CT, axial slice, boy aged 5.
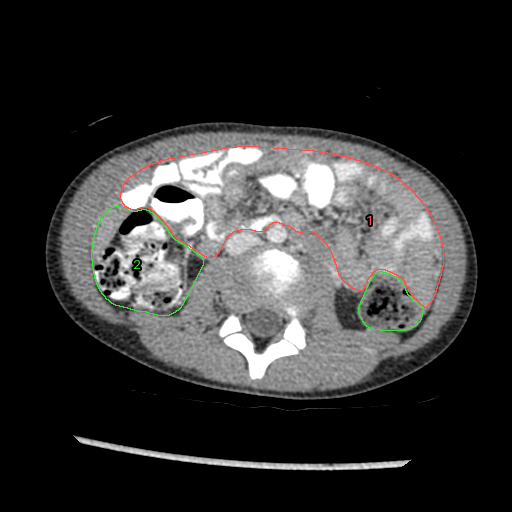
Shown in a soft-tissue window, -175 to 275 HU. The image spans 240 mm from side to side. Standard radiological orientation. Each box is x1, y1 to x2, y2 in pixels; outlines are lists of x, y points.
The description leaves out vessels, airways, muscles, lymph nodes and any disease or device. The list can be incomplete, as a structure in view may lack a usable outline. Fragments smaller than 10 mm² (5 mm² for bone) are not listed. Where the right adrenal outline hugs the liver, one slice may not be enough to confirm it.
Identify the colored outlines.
1: small intestine
2: large intestine
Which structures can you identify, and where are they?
Small intestine: outline [236, 146, 332, 153, 371, 164, 402, 181, 427, 208, 443, 246, 443, 266, 431, 302, 426, 307, 421, 305, 400, 277, 384, 269, 374, 271, 362, 290, 352, 288, 338, 274, 327, 245, 311, 231, 300, 233, 278, 222, 273, 222, 263, 231, 241, 229, 227, 237, 215, 256, 206, 257, 177, 239, 149, 208, 130, 209, 120, 199, 124, 182, 152, 163]
Large intestine: outline [113, 206, 130, 211, 149, 210, 176, 240, 203, 259, 189, 293, 175, 312, 157, 315, 115, 305, 99, 290, 92, 268, 92, 241, 100, 218]; outline [378, 271, 386, 272, 400, 279, 407, 293, 422, 306, 421, 319, 415, 326, 406, 330, 380, 330, 370, 328, 364, 324, 358, 313, 358, 306, 369, 281]
Bones: outline [292, 307, 296, 311, 294, 317, 304, 331, 304, 347, 299, 349, 296, 354, 276, 358, 267, 365, 260, 378, 252, 379, 249, 374, 249, 364, 246, 357, 240, 351, 230, 347, 224, 342, 219, 335, 220, 329, 225, 321, 233, 315, 238, 319, 241, 327, 238, 332, 243, 334, 251, 342, 253, 351, 256, 354, 262, 354, 271, 344, 277, 343, 283, 338, 285, 329, 294, 317, 286, 309]; x1=254 y1=249 x2=299 y2=295
Skin surface: outline [206, 122, 303, 126, 346, 132, 392, 148, 431, 172, 461, 208, 475, 247, 477, 279, 473, 303, 452, 342, 421, 368, 376, 389, 336, 399, 292, 400, 222, 391, 171, 377, 112, 349, 80, 327, 58, 301, 46, 267, 47, 233, 63, 193, 85, 167, 118, 146, 169, 128]